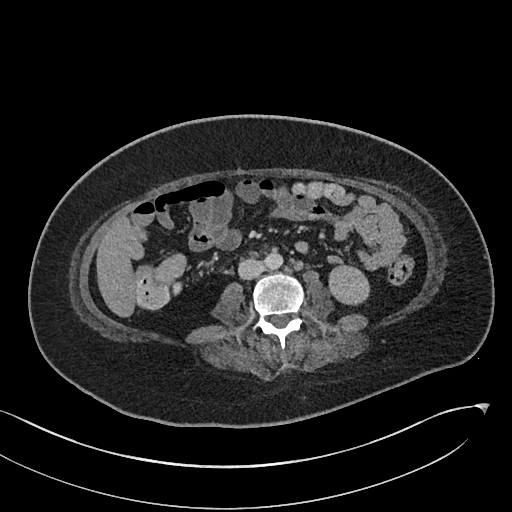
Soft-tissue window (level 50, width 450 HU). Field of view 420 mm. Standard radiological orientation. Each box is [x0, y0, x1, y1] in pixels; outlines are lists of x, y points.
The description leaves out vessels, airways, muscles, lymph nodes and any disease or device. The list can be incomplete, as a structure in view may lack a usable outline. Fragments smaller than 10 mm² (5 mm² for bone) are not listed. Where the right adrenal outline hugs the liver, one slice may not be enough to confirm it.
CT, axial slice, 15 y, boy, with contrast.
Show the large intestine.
At [135, 265, 169, 310]; [172, 280, 182, 296]; [291, 180, 345, 199]; [387, 254, 415, 285].
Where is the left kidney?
At [328, 265, 369, 304].
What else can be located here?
- Liver: outline 122,215 125,215 128,220 128,255 135,283 135,304 133,311 127,317 117,315 108,307 97,279 98,249 110,225
- Small intestine: outline 264,177 284,181 293,194 302,194 337,216 348,213 355,203 352,201 342,206 331,200 341,200 349,192 357,196 370,195 378,204 387,202 399,215 406,243 386,267 367,271 356,252 366,244 354,228 343,241 337,241 334,227 322,219 273,217 270,213 276,202 268,196 262,194 257,202 249,203 236,195 228,223 241,233 241,242 236,249 227,251 214,246 203,251 190,250 188,235 193,219 186,202 169,207 172,229 163,227 154,217 146,227 144,255 139,259 130,257 129,214 138,204 206,179 216,178 228,188 233,188 244,178 259,180; [155, 252, 187, 286]; [294, 240, 309, 254]; [326, 255, 344, 264]
- Bones: outline 280,274 296,280 303,293 302,301 297,311 269,313 263,316 265,321 279,329 284,328 294,319 301,320 299,328 290,331 285,336 283,347 277,335 274,333 264,333 257,325 261,316 254,306 253,295 254,289 260,280
- Skin surface: outline 232,114 291,116 346,126 393,142 435,167 469,207 491,262 493,315 478,350 458,365 340,409 266,427 175,427 132,417 97,400 60,375 40,351 28,311 28,282 34,253 54,208 84,173 126,144 182,122